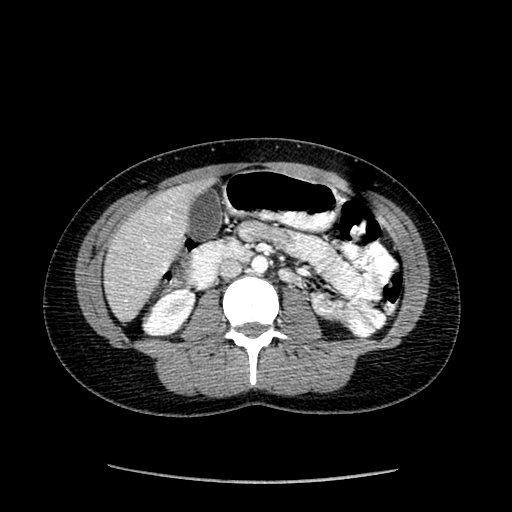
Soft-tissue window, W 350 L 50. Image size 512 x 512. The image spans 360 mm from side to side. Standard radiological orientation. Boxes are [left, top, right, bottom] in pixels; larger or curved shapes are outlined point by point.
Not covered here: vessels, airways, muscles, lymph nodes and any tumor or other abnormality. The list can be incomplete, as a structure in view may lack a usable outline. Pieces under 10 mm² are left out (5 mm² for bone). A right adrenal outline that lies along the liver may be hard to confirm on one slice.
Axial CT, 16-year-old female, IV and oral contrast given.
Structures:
Liver: outline 207,178 214,180 197,189 190,198 176,253 135,315 125,322 120,321 108,303 103,277 106,252 114,234 150,198 174,186
Right kidney: [142, 289, 195, 336]
Large intestine: outline 186,237 188,237 193,242 196,243 196,245 190,251 186,263 186,279 190,286 180,286 169,289 155,298 154,293 158,283 173,261; [331, 195, 385, 246]; [381, 270, 402, 315]
Gallbladder: [186, 188, 222, 242]
Duodenum: outline 218,239 230,240 247,248 251,253 250,260 247,263 242,263 233,257 225,257 219,263 217,278 212,284 207,286 194,284 189,277 189,261 192,252 201,244
Stomach: outline 254,169 274,170 331,185 340,198 337,218 326,230 311,233 276,221 230,215 222,201 222,185 233,174
Small intestine: outline 248,219 343,245 382,246 397,263 382,284 378,300 371,304 384,314 385,322 370,336 360,337 344,323 319,316 312,306 310,294 316,291 332,299 339,299 339,294 307,261 266,241 242,239 236,229 239,223; outline 284,267 291,269 302,279 304,283 302,288 292,283 283,281 279,278 278,271
Bones: [223, 277, 278, 325]; outline 270,329 282,334 283,336 274,336 267,345 264,345 259,350 255,366 255,382 252,384 250,382 250,370 248,362 249,357 247,351 243,346 238,345 231,338 228,337 227,334 233,330 240,332 247,337 255,338
Skin surface: outline 235,138 288,138 347,152 392,176 428,212 441,232 455,266 460,314 451,354 439,374 426,387 393,405 359,413 298,413 250,405 212,415 166,417 115,405 89,391 66,370 50,343 42,302 52,254 72,217 103,184 142,160 185,146